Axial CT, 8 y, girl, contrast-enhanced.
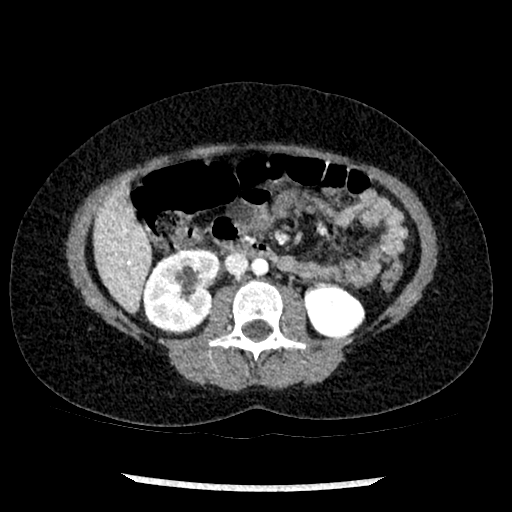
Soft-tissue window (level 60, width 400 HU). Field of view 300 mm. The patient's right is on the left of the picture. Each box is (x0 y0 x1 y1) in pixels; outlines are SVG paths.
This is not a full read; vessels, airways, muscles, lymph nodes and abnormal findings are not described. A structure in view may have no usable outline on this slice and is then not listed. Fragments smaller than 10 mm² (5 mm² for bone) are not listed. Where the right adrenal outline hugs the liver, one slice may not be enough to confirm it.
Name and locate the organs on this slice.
Liver at outline M123 182L127 183L131 210L151 251L139 307L133 313L126 310L110 293L95 265L93 255V229L98 209L108 193Z. The large intestine is at outline M258 151L284 152L288 156L280 163L266 166L236 194L231 203L197 217L205 233L201 244L166 254L154 248L130 200V189L138 178L154 168L182 160L205 157L234 162Z; (379 259 405 293). Right kidney at outline M190 248L210 250L218 257L217 274L209 287L211 306L204 320L193 329L184 332L164 331L151 324L146 317L143 306L144 289L152 269L161 259Z. Duodenum: outline M218 215L228 216L237 226L246 241L251 243L262 241L269 247L271 253L265 256H254L241 251L228 250L219 245L213 240L210 233L211 222L213 218Z. The small intestine is at outline M296 153L333 160L364 171L379 191L405 213L409 238L404 252L392 258L367 287H347L327 280L305 283L280 270L276 262L281 255H297L312 260L363 256L377 237L375 230L360 225L337 227L322 216L303 214L281 219L262 236L253 237L246 234L226 211L267 168L281 164Z. Left kidney: outline M317 283L335 284L362 304L365 310V318L351 334L337 338L327 337L313 326L305 306V292L307 288Z. Skeleton: outline M252 281L263 282L276 289L282 303L278 320L279 331L285 338L304 344V348H286L281 345L276 348L263 349L257 358H254L250 350L232 345L224 347L209 344L210 341L227 336L233 331L235 325L234 299L238 291Z with a hole M254 318L266 320L274 329L267 338L260 342L248 339L241 331L242 324Z. The outer skin contour is at outline M237 81L306 86L367 104L411 133L459 183L485 236L493 300L489 325L479 350L447 386L411 405L354 419H302L254 409L194 427H150L116 421L80 409L58 396L29 367L12 324L10 265L20 222L43 182L77 147L115 119L173 94Z.